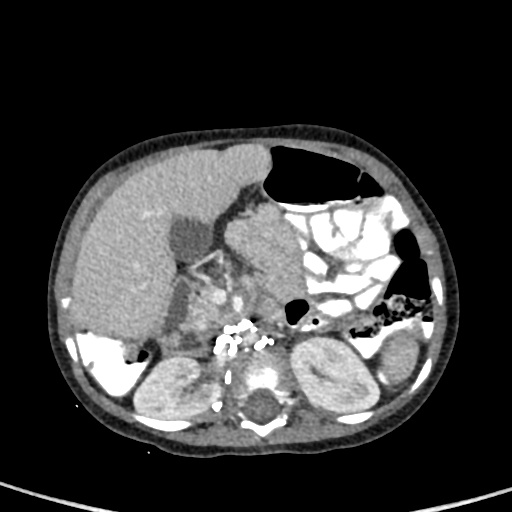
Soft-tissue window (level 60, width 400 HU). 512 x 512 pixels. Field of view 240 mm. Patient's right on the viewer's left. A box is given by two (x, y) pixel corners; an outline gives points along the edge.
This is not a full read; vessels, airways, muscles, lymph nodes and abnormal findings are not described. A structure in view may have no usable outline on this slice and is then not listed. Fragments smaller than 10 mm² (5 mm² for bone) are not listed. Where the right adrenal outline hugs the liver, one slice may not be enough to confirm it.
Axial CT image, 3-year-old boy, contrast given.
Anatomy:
Vertebral canal: (246, 390)-(278, 423). Liver: outline (247, 143) (264, 147) (268, 155) (266, 171) (258, 180) (238, 189) (236, 198) (216, 216) (213, 225) (189, 212) (176, 212) (168, 220) (164, 240) (175, 270) (150, 329) (142, 336) (127, 336) (74, 325) (71, 321) (71, 294) (80, 249) (98, 210) (114, 190) (128, 178) (168, 158) (201, 149) (222, 152). The gallbladder is at (166, 213)-(210, 262). The spleen is at (382, 338)-(418, 380). Pancreas: (190, 284)-(219, 331). Duodenum at outline (178, 275) (184, 276) (194, 287) (189, 306) (189, 323) (191, 328) (204, 338) (209, 347) (208, 353) (204, 356) (168, 355) (161, 348) (156, 336) (156, 320) (166, 300) (172, 281); (257, 296)-(282, 319). The small bowel is at outline (389, 194) (397, 198) (409, 222) (390, 238) (391, 249) (399, 262) (369, 308) (350, 313) (326, 327) (296, 331) (287, 326) (281, 303) (256, 283) (251, 264) (224, 240) (230, 221) (251, 216) (263, 202) (295, 214) (309, 215) (350, 207) (377, 210). Large bowel at outline (75, 328) (138, 340) (150, 347) (151, 361) (127, 396) (113, 399) (94, 384) (80, 359) (73, 334); outline (272, 143) (290, 144) (344, 157) (371, 173) (387, 192) (376, 208) (346, 206) (299, 213) (281, 207) (261, 189) (262, 181) (270, 170) (268, 147); outline (405, 227) (412, 229) (417, 236) (429, 265) (434, 310) (432, 336) (427, 343) (408, 334) (393, 336) (372, 358) (363, 359) (344, 338) (342, 331) (375, 304) (390, 275) (399, 265) (400, 259) (392, 246) (392, 237); (376, 368)-(390, 386). Right kidney at outline (171, 357) (188, 357) (197, 362) (196, 368) (183, 381) (185, 390) (193, 390) (204, 384) (215, 382) (220, 386) (218, 398) (201, 413) (183, 419) (159, 419) (140, 414) (133, 405) (136, 390) (156, 364). Left kidney at outline (313, 337) (332, 338) (353, 350) (378, 387) (379, 398) (375, 404) (354, 413) (341, 413) (317, 407) (307, 398) (294, 377) (291, 354) (300, 342). Bone at (66, 339)-(76, 358); (138, 416)-(187, 431); (242, 417)-(285, 435); outline (263, 367) (270, 367) (276, 372) (277, 382) (275, 388) (284, 394) (284, 398) (282, 400) (277, 396) (272, 389) (267, 387) (257, 387) (251, 389) (248, 386) (247, 377) (250, 371) (254, 368); (340, 412)-(369, 423); (414, 361)-(430, 386); (433, 279)-(441, 299). Body surface (skin) at outline (286, 124) (328, 126) (370, 143) (407, 176) (437, 219) (451, 253) (459, 299) (455, 341) (438, 382) (421, 406) (390, 432) (361, 445) (322, 453) (190, 458) (167, 453) (113, 431) (77, 399) (60, 371) (50, 343) (48, 276) (56, 239) (68, 208) (83, 184) (103, 163) (143, 140) (189, 130).